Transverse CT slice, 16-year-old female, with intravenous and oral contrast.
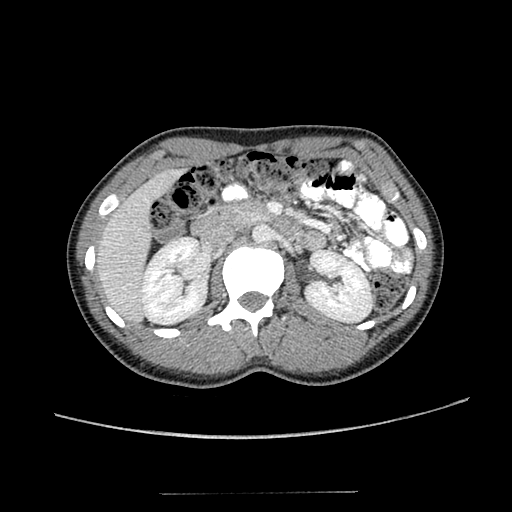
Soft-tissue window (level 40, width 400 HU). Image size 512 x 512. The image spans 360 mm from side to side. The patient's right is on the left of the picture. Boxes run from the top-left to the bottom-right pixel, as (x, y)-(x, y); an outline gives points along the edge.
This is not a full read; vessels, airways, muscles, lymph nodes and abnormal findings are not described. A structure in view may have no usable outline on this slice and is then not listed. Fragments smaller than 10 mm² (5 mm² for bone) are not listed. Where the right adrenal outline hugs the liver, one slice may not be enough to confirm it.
Anatomy:
Liver: outline (181, 167) (185, 169) (147, 206) (148, 247) (143, 260) (140, 292) (142, 319) (138, 323) (131, 322) (115, 311) (102, 286) (98, 254) (104, 229) (114, 213) (138, 188) (164, 171)
Right kidney: outline (181, 235) (194, 238) (207, 258) (208, 281) (205, 300) (194, 314) (181, 321) (171, 325) (154, 323) (146, 317) (143, 309) (144, 271) (151, 258) (164, 244)
Large intestine: outline (247, 151) (320, 159) (329, 164) (320, 174) (304, 179) (298, 191) (291, 196) (262, 193) (237, 179) (226, 184) (219, 201) (203, 213) (174, 221) (158, 230) (150, 228) (151, 204) (184, 173) (198, 164); (370, 268)-(408, 311)
Gallbladder: outline (179, 222) (182, 222) (185, 225) (185, 228) (181, 233) (163, 242) (156, 240) (155, 234) (157, 232)
Duodenum: outline (224, 204) (227, 205) (231, 210) (231, 215) (233, 218) (231, 222) (219, 222) (211, 228) (198, 234) (194, 234) (192, 232) (192, 224) (197, 219) (205, 215) (210, 210)
Small intestine: (222, 183)-(252, 203); (296, 228)-(327, 249); outline (341, 159) (356, 165) (365, 175) (367, 188) (379, 195) (388, 208) (401, 215) (409, 234) (407, 244) (414, 255) (413, 270) (410, 273) (386, 266) (365, 270) (343, 250) (359, 234) (374, 236) (374, 231) (353, 212) (333, 201) (314, 202) (299, 196) (305, 180) (319, 178)
Pancreas: (231, 201)-(269, 225)
Spinal canal: (240, 291)-(265, 311)
Left kidney: outline (318, 249) (332, 250) (345, 256) (363, 272) (369, 285) (372, 307) (369, 314) (361, 321) (355, 323) (339, 321) (316, 309) (306, 299) (304, 295) (306, 286) (313, 280) (323, 279) (309, 262) (310, 255)
Bones: (85, 246)-(95, 269); outline (110, 195) (114, 195) (118, 203) (110, 212) (103, 216) (99, 212) (99, 209) (104, 200); (106, 307)-(124, 327); (154, 328)-(179, 338); outline (239, 247) (252, 250) (257, 248) (272, 250) (280, 256) (283, 262) (283, 279) (275, 291) (270, 295) (254, 290) (247, 291) (237, 299) (243, 308) (251, 312) (261, 309) (268, 300) (271, 300) (272, 314) (263, 317) (258, 322) (255, 335) (250, 324) (243, 318) (230, 320) (230, 329) (227, 331) (220, 324) (210, 325) (207, 322) (229, 303) (222, 272) (227, 258); (358, 321)-(374, 329); (393, 194)-(398, 199); (402, 286)-(415, 308); (413, 228)-(426, 248)
Skin surface: outline (301, 124) (349, 126) (376, 134) (394, 151) (429, 199) (441, 228) (443, 265) (437, 292) (419, 327) (382, 363) (353, 379) (332, 385) (303, 385) (257, 372) (218, 387) (194, 389) (155, 381) (129, 369) (104, 347) (87, 325) (68, 276) (68, 237) (88, 194) (127, 153) (148, 138) (167, 130) (188, 126) (267, 128)